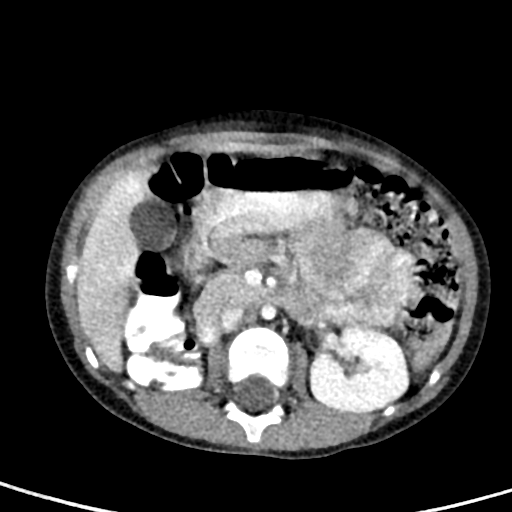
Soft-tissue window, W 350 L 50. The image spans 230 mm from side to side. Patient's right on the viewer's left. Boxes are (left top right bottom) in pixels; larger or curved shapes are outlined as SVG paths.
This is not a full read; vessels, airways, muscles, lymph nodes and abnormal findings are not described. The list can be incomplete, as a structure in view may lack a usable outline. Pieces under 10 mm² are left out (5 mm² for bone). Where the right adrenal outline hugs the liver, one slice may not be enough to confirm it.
Pediatric CT, axial slice, 5 y, girl, contrast given.
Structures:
[{"structure": "liver", "location": ["outline M133 170L143 173L144 194L125 213V225L135 245V253L121 321V370L115 372L102 361L80 323L77 274L86 238L104 198L118 179Z", "(210 142 295 151)"]},
{"structure": "large bowel", "location": ["outline M141 251L164 255L181 285L179 311L205 366V383L201 387L159 391L141 386L128 376L126 363L131 354L122 336L123 322L134 261Z", "outline M304 148L339 152L396 172L415 185L438 208L449 225L461 271L459 302L443 350L420 386L410 375L403 347L388 334L406 303L416 258L408 250L397 247L380 231L367 227L354 229L321 177L303 172L274 173L237 178L208 187L197 196L182 243L178 238L173 208L159 197H149L144 189L145 168L167 152L233 150L278 154Z"]},
{"structure": "gallbladder", "location": ["(127 198 176 251)"]},
{"structure": "stomach", "location": ["outline M294 174L311 175L324 183L334 204V214L330 218L279 231L209 237L207 256L213 261L214 269L202 283L189 284L173 269L168 255L174 248L184 245L196 204L204 192L239 180Z"]},
{"structure": "duodenum", "location": ["(192 300 221 346)"]},
{"structure": "pancreas", "location": ["(199 276 252 304)"]},
{"structure": "small bowel", "location": ["outline M337 212L354 232L362 229L377 232L396 249L408 252L413 258L403 306L385 330L365 325L338 326L327 321L301 325L283 307L274 303L279 279L273 271L261 264L236 271L209 255L210 239L286 232L327 222Z"]},
{"structure": "left kidney", "location": ["outline M354 326L370 328L392 339L401 349L407 367L409 383L405 391L394 401L374 411L335 409L320 402L310 386V369L318 352L331 356L349 378L371 370L370 364L338 337L345 328Z"]},
{"structure": "bone", "location": ["(67 265 76 281)", "(86 348 97 367)", "outline M230 403H232L241 412L252 418L267 414L272 411L276 406H279L282 411V413L279 416L280 421L278 423L267 425L261 431L258 441H250L247 438V434L244 428L238 422L230 419L227 416L229 410L226 408V406Z", "outline M258 327L274 332L283 340L287 348L285 379L281 385L275 384L259 372L250 373L237 381H233L230 378L229 349L233 341L242 332Z", "(384 408 391 415)", "(430 373 438 382)"]},
{"structure": "body surface (skin)", "location": ["outline M250 108L286 110L329 118L392 144L428 169L460 200L483 238L490 269L489 310L481 343L469 370L453 393L433 412L377 443L310 459L216 453L179 445L124 421L98 403L72 373L53 337L45 300L48 253L60 214L85 173L107 153L139 136L193 118Z"]}]